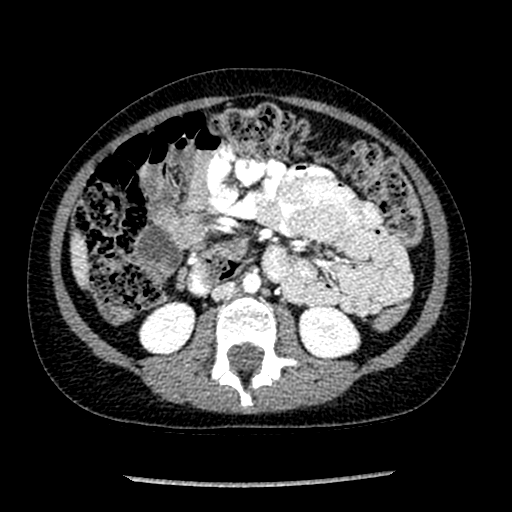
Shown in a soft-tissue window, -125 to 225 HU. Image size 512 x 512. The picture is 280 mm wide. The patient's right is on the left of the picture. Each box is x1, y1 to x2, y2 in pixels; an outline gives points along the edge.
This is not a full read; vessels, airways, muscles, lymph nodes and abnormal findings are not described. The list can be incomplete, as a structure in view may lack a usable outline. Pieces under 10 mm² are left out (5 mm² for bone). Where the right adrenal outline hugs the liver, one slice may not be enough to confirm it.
Axial CT, 5 y, male, with intravenous and oral contrast.
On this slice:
[{"structure": "liver", "location": ["x1=71 y1=230 x2=87 y2=287"]},
{"structure": "large intestine", "location": ["outline [110, 155, 120, 156, 133, 166, 150, 209, 149, 221, 134, 239, 134, 257, 144, 267, 165, 276, 171, 290, 165, 303, 120, 325, 107, 321, 97, 308, 88, 287, 86, 239, 73, 220, 88, 174]", "x1=201 y1=237 x2=250 y2=283", "outline [268, 101, 305, 121, 306, 132, 301, 141, 303, 151, 300, 154, 265, 157, 241, 155, 234, 151, 212, 122, 211, 118, 216, 112, 231, 107, 249, 108]", "outline [364, 141, 378, 144, 386, 155, 394, 157, 413, 188, 423, 226, 421, 241, 414, 248, 407, 246, 388, 231, 377, 204, 341, 170, 343, 155, 340, 146, 344, 143, 353, 145]", "outline [406, 301, 409, 301, 410, 304, 405, 315, 390, 330, 382, 333, 372, 326, 372, 323, 375, 318, 384, 310, 395, 304]"]},
{"structure": "small intestine", "location": ["outline [200, 109, 207, 112, 212, 129, 237, 157, 275, 159, 288, 166, 317, 164, 333, 172, 359, 199, 372, 203, 379, 211, 386, 232, 407, 252, 412, 278, 411, 294, 368, 316, 349, 313, 335, 304, 291, 303, 285, 299, 281, 286, 262, 270, 262, 255, 269, 245, 278, 244, 294, 257, 310, 258, 327, 265, 344, 262, 346, 258, 336, 247, 283, 235, 242, 218, 205, 216, 205, 239, 186, 249, 169, 273, 162, 273, 141, 261, 136, 254, 136, 242, 152, 220, 152, 205, 137, 168, 114, 149, 127, 138, 162, 120]", "x1=176 y1=267 x2=186 y2=290"]},
{"structure": "right kidney", "location": ["x1=139 y1=302 x2=195 y2=354"]},
{"structure": "duodenum", "location": ["x1=186 y1=268 x2=212 y2=296"]},
{"structure": "left kidney", "location": ["outline [318, 305, 331, 306, 338, 309, 354, 325, 359, 335, 359, 346, 354, 351, 337, 357, 324, 358, 314, 355, 306, 349, 299, 329, 300, 317, 305, 309]"]},
{"structure": "bones", "location": ["outline [242, 298, 251, 298, 267, 308, 275, 323, 272, 348, 274, 355, 278, 359, 287, 358, 296, 362, 283, 365, 279, 369, 278, 378, 273, 379, 270, 385, 254, 387, 252, 379, 262, 368, 264, 350, 250, 341, 231, 345, 226, 352, 229, 370, 239, 380, 242, 390, 251, 400, 251, 405, 242, 405, 240, 393, 234, 387, 221, 384, 212, 377, 212, 370, 217, 361, 218, 316, 227, 306]"]},
{"structure": "skin surface", "location": ["outline [221, 68, 303, 70, 355, 90, 383, 109, 413, 138, 447, 185, 461, 215, 469, 248, 469, 324, 463, 349, 450, 376, 430, 400, 411, 413, 389, 421, 349, 428, 197, 430, 138, 425, 106, 419, 82, 409, 62, 393, 42, 366, 30, 330, 26, 279, 33, 225, 52, 182, 81, 145, 121, 109, 165, 84]"]}]